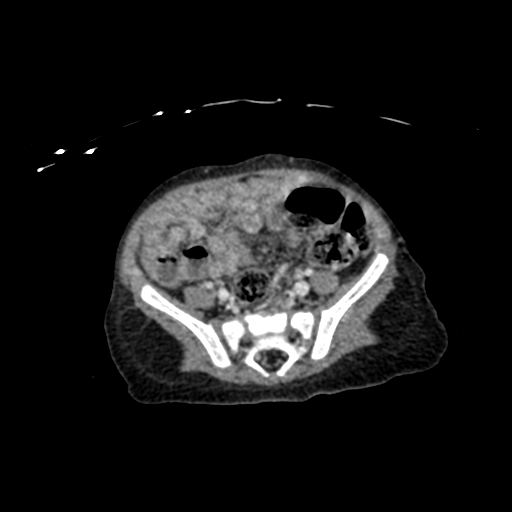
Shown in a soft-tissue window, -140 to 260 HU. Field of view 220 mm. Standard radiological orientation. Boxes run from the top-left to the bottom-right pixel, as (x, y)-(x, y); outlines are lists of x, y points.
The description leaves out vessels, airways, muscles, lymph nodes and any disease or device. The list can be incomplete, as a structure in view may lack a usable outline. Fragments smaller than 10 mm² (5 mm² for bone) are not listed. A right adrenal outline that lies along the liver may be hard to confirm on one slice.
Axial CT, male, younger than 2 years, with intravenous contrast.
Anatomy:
The small bowel is at outline (268, 176) (305, 177) (316, 182) (294, 185) (281, 202) (281, 239) (285, 249) (277, 251) (261, 245) (251, 251) (272, 283) (269, 294) (261, 302) (254, 306) (239, 304) (230, 290) (231, 278) (226, 274) (215, 279) (195, 279) (178, 288) (169, 288) (144, 270) (140, 261) (141, 228) (160, 207) (186, 192). Large bowel: outline (298, 186) (335, 188) (356, 201) (371, 225) (370, 253) (367, 256) (360, 255) (345, 269) (336, 271) (311, 265) (290, 248) (283, 239) (283, 202) (288, 193). The bone is at outline (146, 285) (150, 286) (178, 309) (204, 324) (210, 325) (225, 351) (229, 360) (229, 365) (224, 367) (216, 365) (202, 342) (187, 326) (166, 312) (145, 301) (141, 296) (141, 291); (222, 320)-(243, 350); outline (277, 313) (285, 313) (286, 315) (285, 327) (279, 333) (268, 331) (261, 335) (254, 335) (249, 330) (248, 323) (244, 318) (247, 315) (258, 314) (265, 317) (272, 316); outline (271, 336) (281, 336) (288, 344) (293, 346) (297, 351) (301, 347) (304, 348) (304, 351) (285, 371) (283, 375) (278, 375) (277, 372) (288, 360) (289, 355) (286, 351) (278, 347) (265, 347) (258, 349) (253, 355) (253, 360) (267, 375) (264, 375) (260, 371) (248, 365) (245, 361) (249, 352) (260, 339) (268, 338); (290, 312)-(313, 338); outline (378, 254) (383, 254) (387, 258) (387, 263) (382, 272) (370, 287) (350, 305) (339, 319) (332, 334) (327, 352) (322, 357) (314, 359) (312, 357) (312, 352) (318, 334) (322, 311) (327, 310) (334, 305) (360, 280). The body surface (skin) is at outline (270, 153) (304, 157) (339, 170) (388, 214) (419, 265) (442, 322) (446, 335) (442, 355) (422, 371) (370, 387) (297, 402) (210, 405) (149, 403) (136, 398) (126, 387) (113, 362) (105, 334) (116, 249) (128, 220) (157, 185) (180, 171).